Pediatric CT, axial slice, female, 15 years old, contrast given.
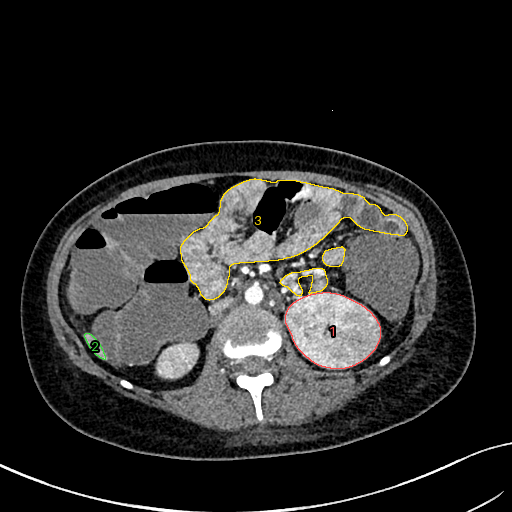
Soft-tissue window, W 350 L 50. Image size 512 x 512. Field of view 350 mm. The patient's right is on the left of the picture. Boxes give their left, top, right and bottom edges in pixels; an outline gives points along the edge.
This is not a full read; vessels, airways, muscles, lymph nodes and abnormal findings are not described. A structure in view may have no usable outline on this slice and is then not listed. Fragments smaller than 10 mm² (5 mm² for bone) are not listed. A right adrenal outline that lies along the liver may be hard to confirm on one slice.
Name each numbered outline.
1: left kidney
2: liver
3: small intestine
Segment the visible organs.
Spinal canal at left=237, top=355, right=267, bottom=374. Liver at outline (85, 333) (91, 334) (99, 342) (105, 355) (105, 359) (99, 357) (91, 350) (84, 337); 1.3 cm². The small intestine is at outline (254, 178) (271, 182) (296, 180) (358, 194) (370, 204) (377, 205) (385, 215) (400, 216) (407, 225) (407, 231) (404, 235) (373, 231) (344, 217) (316, 244) (297, 255) (232, 264) (224, 291) (214, 299) (205, 299) (190, 280) (181, 260) (180, 246) (193, 231) (204, 227) (218, 213) (220, 200) (228, 189); outline (312, 268) (322, 268) (325, 271) (327, 284) (320, 291) (311, 293) (308, 292) (312, 281) (311, 275) (302, 276) (298, 279) (298, 282) (302, 289) (302, 293) (299, 296) (279, 282) (285, 275) (291, 272) (299, 272); left=322, top=246, right=345, bottom=266; 65.5 cm². The large intestine is at outline (198, 182) (217, 188) (220, 191) (219, 203) (205, 223) (185, 236) (178, 246) (177, 257) (187, 272) (189, 295) (200, 300) (207, 310) (208, 329) (198, 339) (163, 345) (145, 364) (113, 365) (92, 331) (96, 316) (102, 312) (78, 313) (69, 306) (66, 289) (74, 241) (100, 212) (122, 199); outline (363, 233) (402, 237) (409, 240) (416, 249) (419, 266) (407, 310) (398, 321) (383, 317) (346, 286) (346, 277) (342, 270) (346, 249) (352, 238); 111.4 cm². Right kidney at left=155, top=343, right=198, bottom=379; 5.7 cm². The left kidney is at outline (322, 292) (340, 294) (361, 304) (379, 323) (380, 338) (375, 349) (355, 365) (345, 368) (318, 365) (306, 357) (292, 339) (285, 323) (288, 307) (304, 296); 26.0 cm². Bones: left=121, top=380, right=131, bottom=387; outline (270, 331) (278, 334) (281, 339) (281, 342) (279, 347) (274, 352) (266, 356) (249, 354) (242, 358) (236, 358) (230, 357) (224, 352) (224, 347) (228, 340) (233, 348) (237, 346) (247, 346) (256, 344) (260, 345) (269, 339) (267, 334); outline (266, 372) (271, 374) (273, 381) (269, 385) (265, 385) (261, 390) (260, 405) (262, 418) (258, 419) (256, 414) (256, 407) (251, 394) (247, 389) (240, 387) (236, 379) (239, 375) (256, 377); left=380, top=357, right=389, bottom=364. Skin surface at outline (218, 140) (279, 140) (339, 150) (401, 174) (434, 201) (461, 248) (475, 307) (475, 340) (471, 358) (459, 382) (444, 398) (405, 423) (339, 447) (227, 461) (173, 459) (122, 449) (78, 431) (51, 409) (32, 376) (20, 321) (24, 275) (41, 233) (71, 198) (112, 170) (167, 148).